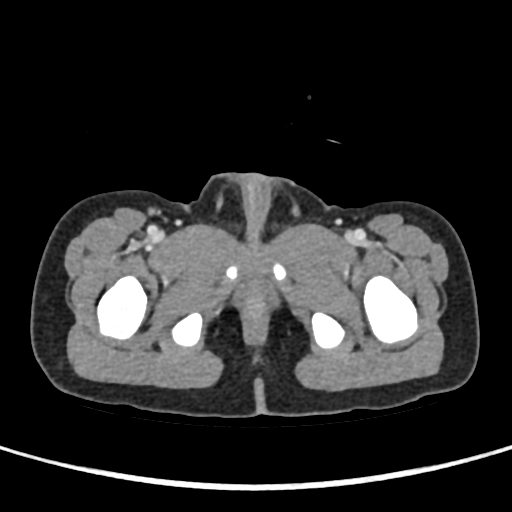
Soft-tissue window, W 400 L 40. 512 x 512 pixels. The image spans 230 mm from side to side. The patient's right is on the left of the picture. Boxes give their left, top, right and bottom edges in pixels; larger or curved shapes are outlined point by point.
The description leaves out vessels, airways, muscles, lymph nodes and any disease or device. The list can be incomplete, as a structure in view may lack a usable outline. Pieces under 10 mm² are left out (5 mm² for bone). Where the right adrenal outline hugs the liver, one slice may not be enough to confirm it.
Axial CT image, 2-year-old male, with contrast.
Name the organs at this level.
Rectum, prostate, right proximal femur and left proximal femur.
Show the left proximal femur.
At left=364, top=277, right=416, bottom=341; 5.0 cm².
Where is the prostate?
At left=247, top=279, right=262, bottom=292.
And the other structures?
Rectum: left=246, top=297, right=265, bottom=316
Right proximal femur: left=98, top=276, right=145, bottom=337; 4.5 cm²
Other bones: left=172, top=313, right=201, bottom=346; left=273, top=264, right=285, bottom=279; left=312, top=312, right=344, bottom=348
Skin surface: outline (232, 172) (284, 178) (342, 206) (406, 201) (426, 206) (441, 215) (463, 245) (475, 287) (479, 347) (468, 378) (452, 390) (393, 408) (313, 417) (250, 419) (148, 412) (81, 399) (54, 385) (36, 359) (31, 341) (30, 315) (40, 260) (61, 217) (88, 197) (119, 190) (140, 190) (184, 200) (195, 195) (214, 177)